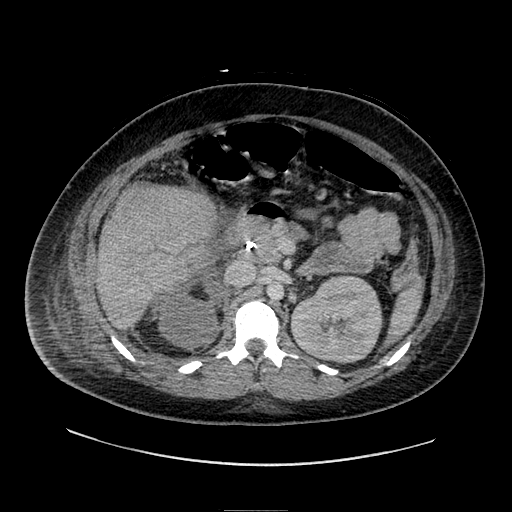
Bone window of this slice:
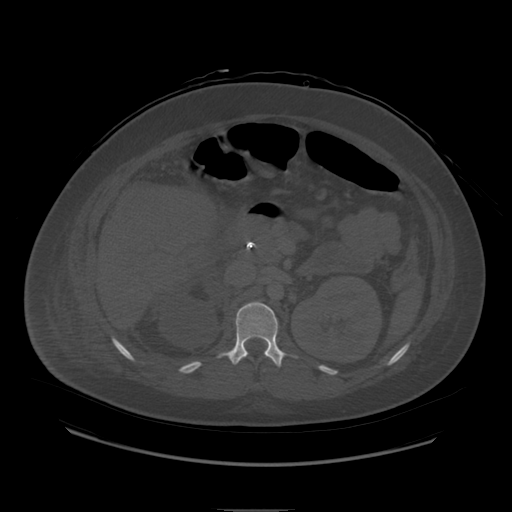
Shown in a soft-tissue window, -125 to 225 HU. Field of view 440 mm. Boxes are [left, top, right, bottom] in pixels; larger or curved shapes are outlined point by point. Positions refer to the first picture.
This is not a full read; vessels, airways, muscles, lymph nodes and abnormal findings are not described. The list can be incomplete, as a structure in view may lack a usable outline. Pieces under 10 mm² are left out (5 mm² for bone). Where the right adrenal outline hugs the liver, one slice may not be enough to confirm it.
Axial CT, 15 y, male, with intravenous and oral contrast.
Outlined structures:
Liver: outline 137,183 181,188 210,198 217,217 218,253 216,260 197,274 153,295 139,321 130,329 121,330 111,323 98,297 99,238 114,202 127,188
Right kidney: outline 181,293 208,304 217,317 217,328 213,337 209,342 197,349 190,350 180,347 164,338 156,329 158,315 163,303 169,297
Large intestine: outline 256,120 326,130 353,142 401,178 405,192 403,199 398,201 369,193 312,167 303,156 286,175 256,176 233,189 205,185 186,172 186,155 198,139 226,126; outline 411,226 413,226 415,239 417,241 418,273 405,286 394,293 391,290 390,286 391,277 394,271 407,256 408,244 411,238
Duodenum: outline 259,200 274,200 281,204 284,211 284,219 281,222 269,225 256,236 255,246 257,252 264,260 261,263 249,261 236,255 232,251 227,239 227,233 238,216 250,204
Spinal canal: [246, 337, 264, 353]
Pancreas: outline 275,226 296,227 301,231 304,238 299,241 295,241 292,237 285,237 280,239 276,243 276,247 281,255 281,259 278,261 271,261 260,252 257,245 257,239 264,231
Left kidney: outline 335,276 352,276 367,282 375,291 380,305 382,321 378,336 369,353 354,362 333,362 316,357 304,350 291,332 290,322 295,307 311,297 323,282
Small intestine: outline 370,205 375,205 383,213 397,213 401,228 399,242 402,246 397,254 384,255 366,274 294,273 322,242 340,239 335,225 347,212 357,214
Spleen: outline 419,276 421,276 423,280 423,289 415,319 404,335 385,348 383,346 384,340 397,298 400,293
Bones: outline 112,337 115,338 131,354 133,360 127,358 119,351 114,345; [179, 361, 201, 373]; outline 253,301 260,301 268,306 277,319 276,344 286,354 282,358 279,366 264,355 267,344 259,337 251,337 244,343 248,354 236,364 233,364 226,355 217,357 221,352 229,351 235,345 236,313 243,305; [318, 365, 337, 375]; outline 407,343 409,343 409,345 402,356 398,360 388,365 387,362 390,358 402,346
Skin surface: outline 253,81 336,90 375,102 422,135 444,162 475,223 485,268 481,312 463,356 438,383 409,401 360,417 293,425 204,425 159,419 112,405 64,383 48,370 36,353 24,314 24,285 32,248 60,193 86,159 114,131 147,108 201,86